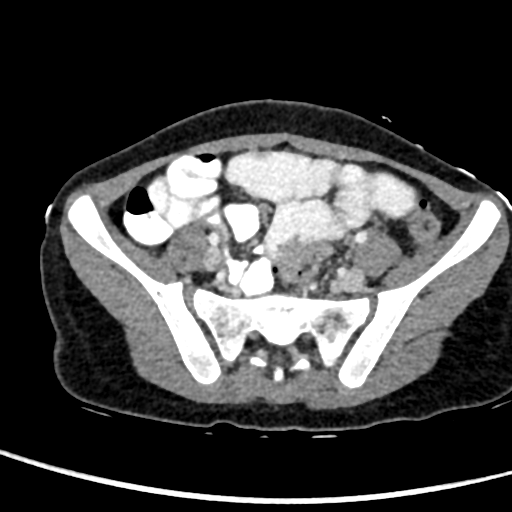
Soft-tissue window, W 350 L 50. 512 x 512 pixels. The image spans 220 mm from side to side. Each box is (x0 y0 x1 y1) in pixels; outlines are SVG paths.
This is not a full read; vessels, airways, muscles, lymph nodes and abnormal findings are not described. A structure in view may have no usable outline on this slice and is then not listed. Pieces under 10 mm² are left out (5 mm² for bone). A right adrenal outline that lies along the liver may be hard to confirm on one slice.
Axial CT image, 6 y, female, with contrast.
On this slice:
Large intestine at (123 185 172 245); outline M324 243L331 245L334 253L327 256L322 261L315 276L309 282L304 284L288 283L273 273L270 266L275 260L310 246Z; (408 196 441 243). The small intestine is at outline M199 151L214 153L222 165L243 153L278 151L356 164L369 171H385L414 189V204L398 218L375 211L362 225L349 229L339 239L311 243L272 259L268 263L273 277L271 288L247 296L226 280L228 272L220 233L201 221L176 228L159 213L148 192L150 181L163 176L175 159Z. Bones at outline M86 195L93 203L109 236L128 259L157 282L164 285L181 283L183 302L219 366L220 373L214 381L202 383L193 376L182 359L158 305L142 283L124 267L92 246L73 226L68 212L77 199Z; outline M199 289L229 299L274 295L331 301L366 298L369 311L330 365L325 363L317 340L307 331H302L289 343L278 344L252 329L243 337L236 356L228 360L222 355L208 324L194 307V294Z; (252 358 262 365); (295 360 307 367); outline M484 200L491 202L500 214L486 240L418 291L364 381L356 387L345 385L339 377L340 369L373 319L378 305V294L415 281L435 265L461 237Z. Skin surface at outline M264 98L312 102L354 112L419 144L510 196V397L428 419L323 436L163 423L91 406L62 386L54 368L52 332L39 275L44 219L56 193L82 168L182 118L231 102Z.